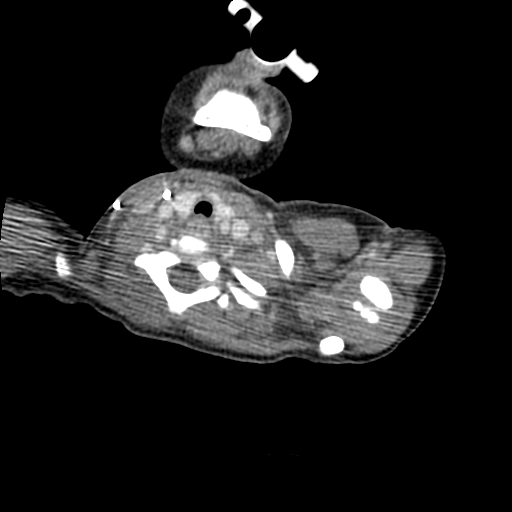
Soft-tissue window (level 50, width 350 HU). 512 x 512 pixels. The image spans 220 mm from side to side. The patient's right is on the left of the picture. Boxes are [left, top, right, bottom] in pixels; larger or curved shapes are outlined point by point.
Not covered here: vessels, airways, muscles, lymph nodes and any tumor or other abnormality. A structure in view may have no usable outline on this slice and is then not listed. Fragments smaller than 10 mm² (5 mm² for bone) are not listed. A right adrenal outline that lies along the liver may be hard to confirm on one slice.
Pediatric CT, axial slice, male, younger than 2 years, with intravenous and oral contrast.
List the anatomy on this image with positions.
| Label | Position |
|---|---|
| Vertebral canal | [169, 264, 201, 293] |
| Esophagus | [185, 219, 213, 237] |
| Bone | outline 161,252 170,252 179,259 178,262 165,269 168,283 176,291 183,294 190,294 201,288 214,286 218,289 219,293 209,300 189,305 179,313 172,311 164,294 149,274 135,263 136,258 143,254 158,254; [178, 236, 205, 252]; outline 223,90 241,95 251,101 257,110 259,122 270,131 270,136 267,140 259,140 229,128 201,125 194,121 198,110 218,92; [198, 261, 219, 281]; [230, 286, 257, 308]; [233, 268, 265, 296]; [275, 240, 293, 275]; [320, 336, 343, 354]; [353, 301, 378, 322]; [360, 276, 392, 310] |
| Body surface (skin) | outline 243,50 248,50 260,64 278,69 267,81 284,96 291,116 279,157 269,169 246,179 247,186 276,201 307,200 348,206 394,228 428,232 443,244 445,271 433,303 418,325 384,355 359,363 320,362 302,357 286,357 269,363 241,361 172,341 138,335 82,301 66,302 47,293 17,294 6,285 0,270 0,231 8,196 29,198 49,207 78,234 87,236 106,208 119,200 125,190 145,178 173,168 161,150 160,125 168,97 179,79 195,67 228,62 |